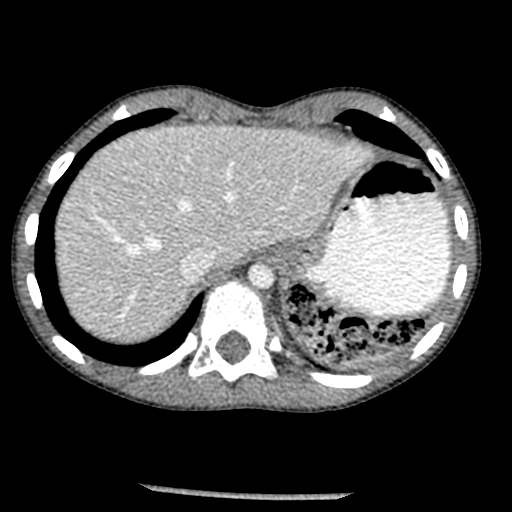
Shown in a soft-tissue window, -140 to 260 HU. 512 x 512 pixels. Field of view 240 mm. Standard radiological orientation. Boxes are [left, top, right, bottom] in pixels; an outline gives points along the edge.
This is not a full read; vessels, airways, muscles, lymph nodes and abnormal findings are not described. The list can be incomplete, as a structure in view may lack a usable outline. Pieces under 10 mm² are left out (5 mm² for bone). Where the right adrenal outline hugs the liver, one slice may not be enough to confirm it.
Pediatric CT, axial slice, male, 6 years old, IV and oral contrast given.
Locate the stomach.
Outline 387,155 409,159 425,168 441,188 450,217 452,264 449,282 436,303 417,316 376,317 345,309 307,282 277,252 282,245 299,242 316,233 328,218 346,181 365,165.
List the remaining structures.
- Spinal canal: [216, 330, 248, 364]
- Right lung: outline 161,108 171,111 171,115 122,133 91,154 65,190 53,220 53,263 59,294 72,320 100,342 116,346 148,342 174,325 197,297 201,299 193,324 175,349 148,363 120,365 84,352 59,332 51,321 36,277 36,238 40,214 48,197 77,154 112,124
- Left lung: outline 347,110 360,110 394,125 421,149 423,157 415,157 388,149 361,138 354,132 350,125 337,119 341,113
- Liver: outline 174,124 271,127 313,139 365,145 375,148 378,153 343,181 327,215 313,233 290,242 281,241 255,249 239,263 225,262 216,266 192,290 173,318 154,335 130,342 109,340 83,327 63,295 55,241 58,214 69,189 93,155 127,134
- Large intestine: outline 282,268 291,270 339,309 359,316 405,320 439,311 415,345 385,363 358,370 326,367 307,355 286,326 280,303
- Bones: [24, 213, 37, 244]; [27, 273, 41, 307]; [47, 152, 73, 183]; [52, 336, 84, 363]; [113, 105, 129, 119]; outline 190,333 196,337 196,346 178,362 162,372 156,374 140,373 140,370 142,368 165,358 174,352 182,345; outline 229,282 247,287 261,303 263,323 267,331 264,349 270,357 275,376 260,376 248,372 229,381 215,369 194,378 189,374 190,365 202,342 201,326 209,296 217,287 with a hole 231,329 244,335 251,346 250,352 233,365 224,360 215,349 218,339; [269, 336, 281, 351]; [311, 372, 371, 388]; [379, 107, 395, 121]; outline 440,322 442,322 444,325 437,339 423,353 416,358 412,358 411,356 414,352 413,349 430,329; [427, 148, 449, 178]; [453, 264, 466, 298]; [454, 205, 468, 239]
- Skin surface: outline 166,85 198,86 256,105 276,104 327,88 364,88 402,106 434,136 456,167 475,207 481,263 477,285 463,318 448,343 430,363 404,382 371,399 332,411 174,411 136,403 101,389 70,372 43,349 20,311 12,284 12,235 22,204 48,160 95,114 128,93